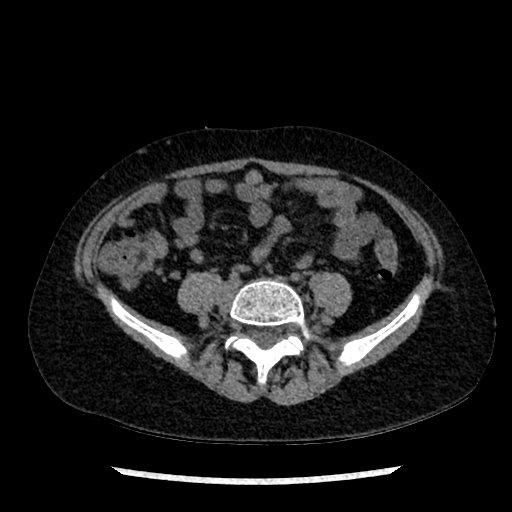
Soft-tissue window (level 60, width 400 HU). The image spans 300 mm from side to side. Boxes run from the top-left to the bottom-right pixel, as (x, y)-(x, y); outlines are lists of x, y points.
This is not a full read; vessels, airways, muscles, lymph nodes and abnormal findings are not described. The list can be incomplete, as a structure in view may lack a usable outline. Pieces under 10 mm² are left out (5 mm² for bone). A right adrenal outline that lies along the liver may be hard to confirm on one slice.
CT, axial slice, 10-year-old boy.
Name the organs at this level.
Small intestine, large intestine and urinary bladder.
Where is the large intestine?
At (98, 229)-(153, 289); (374, 227)-(397, 280).
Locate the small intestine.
Outline (160, 182) (166, 185) (165, 192) (161, 198) (158, 201) (146, 203) (133, 209) (129, 213) (128, 217) (131, 220) (135, 221) (134, 224) (128, 226) (119, 225) (116, 219) (120, 211) (147, 188); (143, 230)-(167, 259); outline (188, 178) (197, 179) (202, 183) (207, 179) (222, 179) (225, 180) (230, 187) (226, 191) (218, 194) (207, 191) (201, 194) (201, 202) (204, 210) (204, 224) (197, 230) (199, 239) (192, 246) (179, 249) (175, 243) (177, 235) (172, 227) (171, 220) (175, 216) (184, 215) (184, 200) (174, 191) (173, 187) (177, 180); (190, 249)-(205, 264); (232, 264)-(251, 272); outline (236, 183) (242, 183) (247, 186) (256, 186) (260, 184) (269, 184) (272, 186) (273, 194) (269, 201) (272, 211) (271, 217) (273, 218) (280, 213) (291, 224) (291, 229) (277, 239) (264, 261) (257, 266) (250, 258) (250, 251) (268, 232) (273, 219) (271, 218) (261, 227) (254, 226) (247, 216) (248, 202) (239, 199) (236, 194); outline (287, 178) (332, 178) (361, 189) (363, 199) (356, 203) (357, 211) (359, 213) (368, 210) (373, 212) (380, 218) (382, 225) (360, 248) (362, 259) (359, 264) (348, 263) (330, 252) (336, 227) (330, 221) (331, 211) (318, 205) (316, 197) (310, 193) (297, 189) (284, 192) (281, 183); (294, 250)-(314, 268).
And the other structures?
- Urinary bladder: (244, 169)-(262, 184)
- Bones: outline (112, 299) (114, 299) (129, 314) (139, 321) (151, 328) (175, 338) (184, 347) (185, 352) (181, 354) (179, 357) (176, 357) (164, 351) (145, 334) (121, 319) (112, 308); outline (232, 336) (235, 336) (237, 339) (247, 338) (262, 350) (268, 350) (282, 340) (287, 339) (290, 336) (295, 336) (301, 342) (302, 349) (297, 354) (283, 355) (270, 367) (265, 376) (265, 381) (261, 382) (259, 381) (258, 368) (256, 363) (241, 350) (236, 348) (233, 345) (233, 342) (231, 342) (226, 347) (227, 340); outline (258, 282) (275, 282) (289, 287) (301, 303) (303, 310) (302, 326) (296, 321) (276, 325) (258, 325) (246, 323) (232, 317) (230, 312) (237, 295) (244, 287); outline (414, 295) (418, 296) (419, 303) (411, 316) (380, 340) (357, 361) (347, 365) (340, 359) (344, 350) (344, 346) (347, 343) (371, 335) (385, 327) (399, 315)
- Skin surface: outline (291, 125) (334, 130) (386, 152) (411, 170) (455, 219) (483, 274) (495, 311) (495, 338) (491, 353) (469, 394) (458, 404) (431, 417) (365, 437) (312, 443) (260, 441) (236, 444) (183, 441) (141, 433) (108, 419) (76, 411) (58, 398) (43, 379) (32, 355) (28, 314) (34, 287) (50, 246) (79, 198) (121, 159) (160, 138) (199, 128) (259, 129)